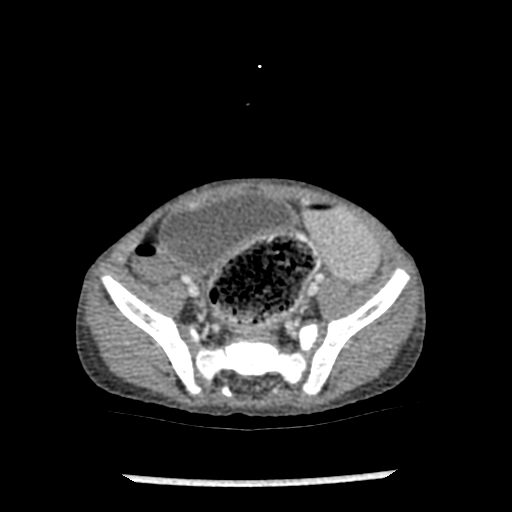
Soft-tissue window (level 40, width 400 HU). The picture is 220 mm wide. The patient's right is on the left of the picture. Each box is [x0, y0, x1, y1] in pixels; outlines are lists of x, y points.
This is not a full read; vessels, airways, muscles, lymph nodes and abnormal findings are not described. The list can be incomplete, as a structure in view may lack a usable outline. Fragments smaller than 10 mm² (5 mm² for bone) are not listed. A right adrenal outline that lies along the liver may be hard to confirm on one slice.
Axial CT image, 2 y, male, IV and oral contrast given.
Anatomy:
Small intestine: [131, 241, 178, 283]; outline 304,196 324,198 343,205 373,232 381,248 381,259 370,277 361,282 351,282 328,268 304,224 300,204 300,199; about 11.1 cm² on this slice
Urinary bladder: outline 244,189 261,190 285,200 296,213 295,224 245,241 205,273 185,267 162,247 160,229 173,211; about 12.9 cm² on this slice
Large intestine: outline 286,231 305,236 319,259 299,302 289,312 267,324 241,330 226,327 213,315 205,298 210,278 244,244 266,234; about 14.5 cm² on this slice
Skeleton: outline 104,276 111,277 151,309 172,320 190,355 193,382 200,389 197,393 192,393 188,389 163,348 154,338 122,313 103,282 102,278; [191, 330, 197, 339]; outline 241,341 269,344 277,350 278,354 288,356 299,354 305,362 305,367 295,382 286,379 279,371 243,374 232,368 220,368 210,378 207,378 200,371 196,363 200,351 224,351 227,346; [222, 387, 230, 395]; [299, 324, 317, 350]; outline 397,269 403,270 409,277 396,298 384,312 348,338 339,350 319,389 311,394 306,392 303,388 310,376 313,357 324,342 329,323 347,317 364,305 390,280
Outer skin contour: outline 230,178 285,178 306,182 360,206 382,222 401,243 421,278 425,296 425,331 415,364 394,387 364,401 313,415 212,417 121,397 103,389 88,375 76,347 76,310 90,267 109,246 167,200 201,184